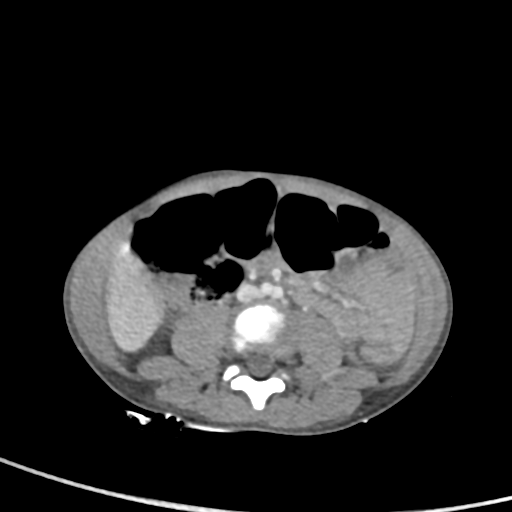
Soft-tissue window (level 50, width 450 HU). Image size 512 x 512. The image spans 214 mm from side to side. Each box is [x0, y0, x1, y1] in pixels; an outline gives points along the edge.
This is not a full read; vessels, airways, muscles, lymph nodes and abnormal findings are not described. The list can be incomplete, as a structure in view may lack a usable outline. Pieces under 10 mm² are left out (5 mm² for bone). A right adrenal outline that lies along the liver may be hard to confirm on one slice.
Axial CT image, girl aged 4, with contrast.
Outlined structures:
Liver: outline 121,242 151,280 163,307 161,324 139,350 131,353 117,345 106,315 105,286 108,271
Large intestine: outline 260,175 272,178 287,190 369,208 387,229 392,242 391,251 362,263 312,275 290,273 279,257 269,251 254,261 243,283 226,301 171,316 154,280 124,241 127,229 137,218 165,200 238,184; [346, 342, 397, 368]
Small intestine: outline 395,249 401,252 409,266 415,298 411,343 399,359 393,349 372,341 357,340 346,345 326,318 295,302 288,293 287,283 291,276 311,277 336,272 372,262
Bones: outline 231,366 236,366 238,368 239,375 248,376 260,382 273,377 279,378 283,374 285,374 287,378 283,380 284,388 282,391 270,394 266,398 263,407 261,409 256,409 254,408 248,395 243,390 232,388 230,384 231,381 229,379 224,378 224,373; [235, 305, 282, 349]
Skin surface: outline 214,170 297,175 330,182 396,214 424,238 447,275 452,296 452,318 441,353 414,389 378,415 338,431 316,435 271,431 251,433 225,428 208,429 191,425 172,413 138,409 97,375 74,343 64,314 64,283 75,256 91,235 117,214 175,182